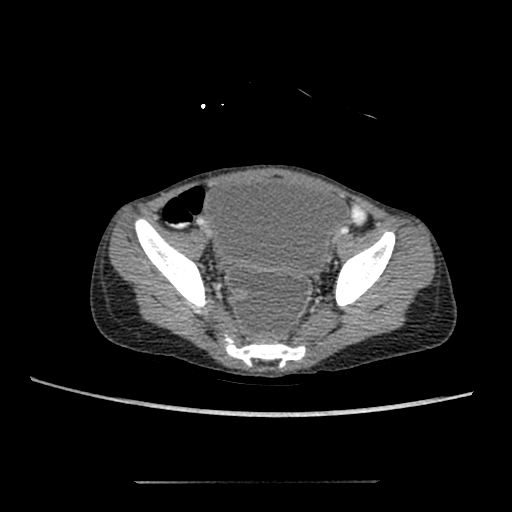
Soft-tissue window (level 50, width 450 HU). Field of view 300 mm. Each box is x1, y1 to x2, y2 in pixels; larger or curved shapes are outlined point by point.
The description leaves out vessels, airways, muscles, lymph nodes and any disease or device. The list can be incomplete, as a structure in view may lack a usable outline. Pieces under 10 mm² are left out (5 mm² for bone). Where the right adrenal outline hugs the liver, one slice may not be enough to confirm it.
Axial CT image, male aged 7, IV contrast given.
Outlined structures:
Large bowel at outline [195, 184, 201, 184, 206, 187, 201, 211, 186, 228, 173, 228, 165, 225, 160, 216, 160, 209, 163, 204, 171, 197]; area 4.8 cm². Bladder: outline [259, 179, 296, 182, 328, 192, 346, 203, 347, 216, 336, 230, 320, 270, 303, 272, 229, 263, 218, 257, 204, 211, 208, 192, 219, 184]; area 36.5 cm². The rectum is at outline [228, 266, 292, 272, 305, 275, 309, 279, 309, 301, 288, 332, 278, 337, 248, 337, 243, 333, 232, 307, 226, 279]; area 16.7 cm². Small bowel: outline [352, 201, 358, 203, 367, 212, 367, 218, 365, 222, 360, 226, 356, 225, 351, 218, 350, 203]; area 1.1 cm². Bone at outline [139, 219, 145, 220, 168, 245, 195, 264, 204, 288, 205, 303, 202, 306, 199, 307, 189, 302, 147, 256, 136, 231, 135, 224]; outline [227, 337, 232, 340, 232, 343, 238, 349, 252, 344, 282, 344, 290, 348, 297, 348, 303, 346, 305, 350, 304, 354, 299, 359, 288, 359, 281, 367, 280, 363, 282, 359, 280, 357, 272, 359, 251, 357, 249, 359, 251, 364, 248, 365, 242, 359, 234, 357, 227, 352, 226, 346, 229, 343, 226, 340]; outline [387, 231, 393, 233, 394, 244, 383, 271, 357, 299, 344, 306, 339, 305, 336, 301, 335, 291, 343, 265, 350, 258, 359, 255, 372, 246]. The body surface (skin) is at outline [259, 164, 311, 170, 420, 220, 441, 251, 453, 289, 456, 318, 449, 337, 436, 347, 408, 355, 339, 371, 276, 379, 221, 373, 177, 359, 127, 349, 109, 340, 94, 321, 90, 284, 98, 245, 116, 212, 133, 200, 206, 172].